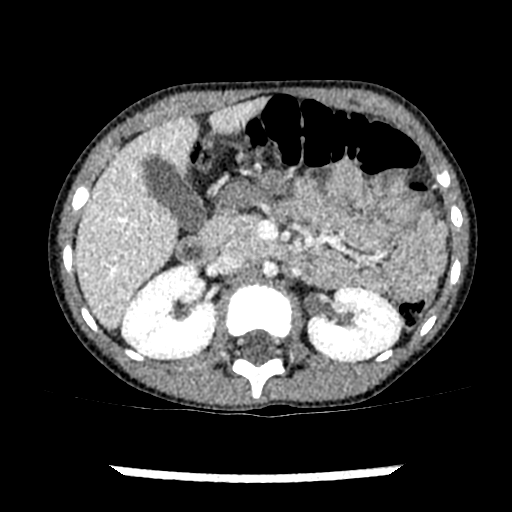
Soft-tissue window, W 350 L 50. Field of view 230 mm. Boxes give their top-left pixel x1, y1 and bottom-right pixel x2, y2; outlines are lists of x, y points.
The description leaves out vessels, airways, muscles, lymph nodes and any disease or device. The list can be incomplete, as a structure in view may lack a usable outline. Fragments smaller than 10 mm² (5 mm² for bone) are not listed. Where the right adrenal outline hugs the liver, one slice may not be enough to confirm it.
Pediatric CT, axial slice, 5-year-old girl, with intravenous contrast.
Structures:
| Structure | Location |
|---|---|
| Vertebral canal | x1=242 y1=330 x2=273 y2=366 |
| Liver | outline [183, 117, 193, 118, 198, 130, 189, 151, 189, 165, 185, 173, 157, 151, 147, 151, 140, 157, 140, 173, 146, 189, 175, 225, 172, 252, 166, 262, 136, 288, 119, 325, 109, 330, 89, 305, 78, 276, 77, 236, 84, 210, 103, 172, 128, 144, 158, 126]; outline [266, 96, 270, 97, 261, 110, 257, 114, 249, 117, 245, 121, 245, 125, 242, 129, 228, 134, 219, 134, 214, 130, 210, 120, 211, 113, 223, 108, 227, 108] |
| Gallbladder | outline [149, 153, 159, 154, 171, 163, 197, 196, 204, 211, 204, 225, 199, 232, 186, 232, 148, 189, 142, 171, 142, 158] |
| Stomach | outline [269, 169, 277, 170, 283, 180, 285, 192, 280, 199, 272, 203, 260, 202, 239, 212, 215, 217, 212, 215, 214, 202, 223, 186, 230, 182, 254, 177] |
| Pancreas | x1=202 y1=214 x2=270 y2=260 |
| Duodenum | x1=174 y1=235 x2=216 y2=264; x1=269 y1=244 x2=290 y2=261 |
| Small bowel | outline [346, 158, 365, 178, 411, 170, 428, 184, 448, 232, 447, 263, 436, 286, 402, 297, 394, 303, 369, 287, 351, 284, 336, 289, 318, 287, 302, 279, 299, 267, 289, 265, 294, 255, 324, 246, 344, 257, 356, 270, 370, 269, 381, 274, 381, 263, 390, 258, 398, 244, 392, 235, 385, 246, 370, 252, 350, 244, 343, 226, 337, 229, 337, 233, 325, 230, 315, 236, 308, 225, 296, 221, 283, 223, 273, 214, 271, 207, 286, 195, 288, 182, 298, 168, 322, 169] with a hole [349, 202, 358, 209, 380, 208, 386, 221, 382, 224, 375, 217, 369, 226, 359, 224, 345, 210] |
| Large bowel | x1=191 y1=137 x2=214 y2=173; outline [278, 93, 305, 96, 337, 108, 374, 114, 404, 131, 420, 149, 421, 161, 411, 169, 394, 168, 366, 176, 357, 163, 346, 156, 315, 168, 300, 164, 287, 168, 270, 166, 263, 152, 238, 152, 226, 160, 218, 151, 220, 140, 244, 129, 247, 121, 259, 115]; outline [432, 290, 435, 290, 436, 293, 423, 317, 415, 328, 410, 331, 406, 331, 404, 329, 405, 319, 397, 309, 398, 304, 406, 298, 423, 294] |
| Right kidney | outline [179, 266, 195, 267, 199, 273, 174, 301, 169, 315, 181, 321, 191, 314, 196, 305, 211, 303, 216, 314, 214, 331, 207, 346, 199, 353, 177, 359, 153, 359, 123, 338, 122, 321, 128, 306, 147, 283] |
| Left kidney | outline [350, 287, 376, 293, 403, 319, 399, 337, 392, 346, 368, 359, 355, 362, 335, 360, 322, 353, 312, 344, 307, 331, 308, 321, 318, 314, 323, 314, 329, 322, 341, 328, 351, 329, 358, 324, 358, 315, 334, 299, 337, 290] |
| Bone | x1=63 y1=245 x2=72 y2=270; x1=72 y1=187 x2=88 y2=210; x1=82 y1=308 x2=96 y2=330; x1=126 y1=350 x2=142 y2=360; outline [254, 286, 270, 288, 288, 300, 291, 310, 290, 327, 284, 336, 275, 336, 261, 328, 249, 330, 240, 335, 234, 335, 228, 330, 226, 321, 230, 300, 241, 290]; outline [239, 359, 243, 359, 256, 367, 261, 366, 269, 360, 278, 359, 280, 360, 284, 370, 280, 374, 274, 374, 270, 376, 264, 382, 259, 396, 255, 398, 252, 394, 252, 386, 250, 381, 246, 377, 236, 373, 232, 369, 234, 363]; x1=377 y1=350 x2=391 y2=361; x1=420 y1=316 x2=435 y2=335; x1=437 y1=171 x2=449 y2=186; x1=450 y1=260 x2=460 y2=283; x1=451 y1=206 x2=462 y2=226 |
| Body surface (skin) | outline [311, 80, 362, 81, 397, 93, 427, 118, 453, 155, 471, 194, 477, 228, 473, 276, 458, 314, 438, 342, 399, 378, 375, 396, 350, 405, 209, 413, 170, 403, 129, 385, 82, 344, 54, 292, 48, 261, 48, 236, 54, 205, 68, 173, 108, 122, 133, 103, 159, 90, 198, 82, 287, 83] |